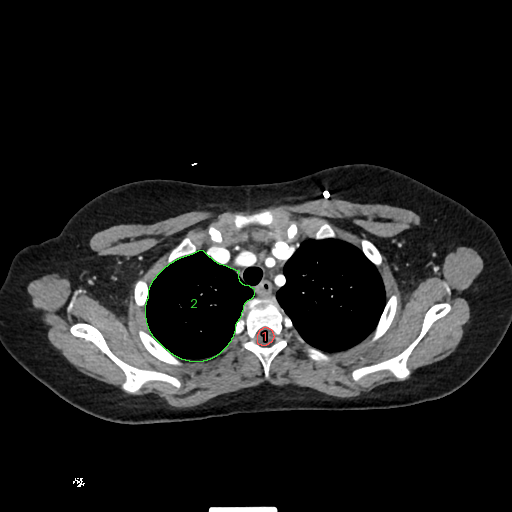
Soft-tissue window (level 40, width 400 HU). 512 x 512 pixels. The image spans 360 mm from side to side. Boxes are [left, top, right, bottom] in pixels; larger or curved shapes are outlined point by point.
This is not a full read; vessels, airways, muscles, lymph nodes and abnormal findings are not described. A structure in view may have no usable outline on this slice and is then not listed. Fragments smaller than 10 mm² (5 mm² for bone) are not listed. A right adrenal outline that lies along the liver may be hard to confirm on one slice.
Axial CT image, 13 y, male, contrast given.
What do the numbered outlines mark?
1: spinal canal
2: right lung
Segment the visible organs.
The spinal canal is at [257, 327, 274, 345]. The right lung is at outline 198,250 203,250 218,263 238,270 239,280 254,288 254,295 244,304 228,345 210,359 189,361 170,353 152,336 146,323 145,304 149,286 156,275 174,260. Left lung: outline 308,240 337,240 354,246 374,266 381,279 385,300 375,326 360,341 345,349 328,351 310,344 276,296 286,284 286,263. The esophagus is at [255, 279, 272, 297]. Bones at outline 77,324 87,324 94,327 102,335 109,350 124,363 140,370 153,371 170,376 179,382 179,386 176,386 168,381 151,379 145,381 134,391 127,390 124,387 127,379 124,371 92,341 76,336 71,332 71,328; [134, 282, 147, 305]; outline 140,332 143,332 150,336 177,362 168,363 162,361 150,353 141,340; outline 186,239 190,241 195,247 195,249 191,252 184,253 169,260 172,252; [209, 228, 221, 241]; outline 265,212 268,212 271,215 272,219 269,223 262,223 256,220 251,220 243,223 240,226 236,225 235,220 238,216 248,219; [236, 321, 243, 332]; outline 283,340 286,344 270,361 267,374 262,361 252,351 244,346 247,342 252,342 261,348 270,348; [246, 300, 281, 337]; [286, 320, 290, 325]; [288, 224, 297, 238]; [312, 350, 324, 359]; [317, 225, 333, 237]; outline 437,304 448,304 450,309 445,315 438,318 432,323 410,352 405,363 405,366 408,371 407,375 404,377 398,377 390,369 384,368 366,373 357,379 354,378 353,373 356,370 387,361 398,356 407,349 419,336 422,330 423,321 426,313 432,306; outline 364,241 369,242 377,250 381,257 379,263 375,263 365,254 362,248 362,242; outline 393,296 396,299 396,308 394,316 388,328 380,336 376,337 375,336 378,325 384,309 389,300. The skin surface is at outline 352,164 393,170 454,200 491,228 510,258 510,329 476,373 451,393 421,403 385,409 261,410 188,421 118,423 87,413 67,402 1,346 0,287 13,260 25,248 58,234 82,207 101,194 145,180 173,180 211,186 272,184.